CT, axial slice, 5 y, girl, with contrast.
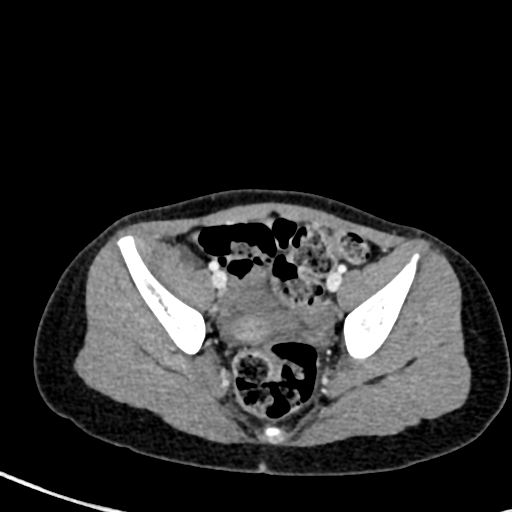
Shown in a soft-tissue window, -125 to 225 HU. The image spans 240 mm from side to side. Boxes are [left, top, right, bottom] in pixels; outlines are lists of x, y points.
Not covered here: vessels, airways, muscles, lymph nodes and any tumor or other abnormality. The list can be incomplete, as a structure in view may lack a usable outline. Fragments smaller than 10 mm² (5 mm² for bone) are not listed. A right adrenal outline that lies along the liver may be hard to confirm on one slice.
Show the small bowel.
Outline 279,216 286,216 300,223 287,246 279,249 269,264 269,289 248,289 231,306 226,307 222,298 228,275 198,248 193,240 194,233 208,225; area 11.2 cm².
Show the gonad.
At [315, 304, 339, 328]; area 1.1 cm².
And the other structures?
- Large bowel: outline 305,223 356,232 369,245 371,257 362,265 341,260 325,276 324,296 312,316 323,333 320,339 270,341 273,333 270,316 276,306 269,278 270,267 277,253 289,248 293,236; area 15.1 cm²
- Bladder: [235, 289, 274, 313]; area 1.7 cm²
- Rectum: outline 294,341 309,342 319,353 317,382 311,398 278,422 266,421 246,411 239,404 232,384 234,354 245,348; area 12.6 cm²
- Uterus with cervix: [232, 316, 270, 342]; area 1.9 cm²
- Bone: outline 126,236 133,238 136,251 152,276 174,297 201,315 205,333 201,345 195,353 187,353 175,343 141,295 118,245 118,241; [268, 430, 275, 433]; outline 415,254 418,257 412,281 388,334 371,354 364,358 355,358 346,346 345,319 358,306 387,285 411,261
- Body surface (skin): outline 247,188 301,191 338,200 387,220 423,230 451,246 471,263 487,286 510,340 510,399 480,435 456,451 396,473 340,479 255,477 178,467 110,447 92,439 47,405 34,376 36,332 54,287 79,251 108,226 134,212 214,192